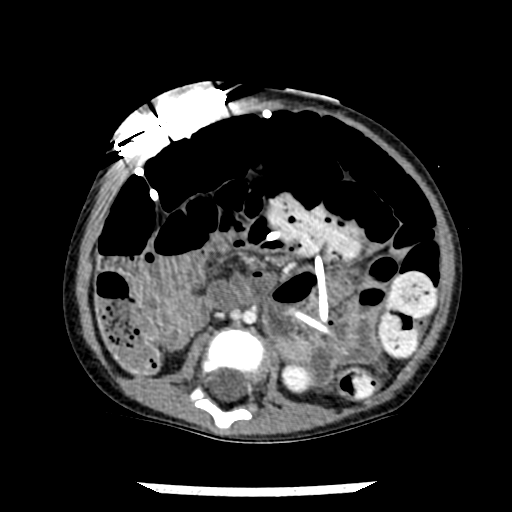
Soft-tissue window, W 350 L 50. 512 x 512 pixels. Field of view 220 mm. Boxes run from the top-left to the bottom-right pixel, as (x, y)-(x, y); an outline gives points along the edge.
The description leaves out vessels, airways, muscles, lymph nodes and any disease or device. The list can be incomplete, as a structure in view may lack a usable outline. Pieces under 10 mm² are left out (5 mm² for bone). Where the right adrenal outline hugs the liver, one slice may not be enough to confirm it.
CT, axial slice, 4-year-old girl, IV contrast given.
Structures:
Small bowel at outline (247, 112) (261, 114) (259, 165) (267, 189) (261, 218) (270, 229) (279, 233) (285, 247) (299, 258) (308, 260) (320, 256) (328, 264) (350, 265) (362, 258) (368, 244) (366, 234) (353, 217) (330, 210) (323, 201) (327, 192) (347, 175) (322, 142) (321, 118) (325, 113) (347, 121) (393, 155) (423, 189) (437, 217) (436, 234) (411, 244) (402, 255) (378, 312) (375, 336) (389, 360) (387, 367) (379, 371) (361, 363) (340, 365) (333, 373) (331, 389) (326, 394) (312, 392) (312, 374) (306, 366) (285, 362) (276, 354) (262, 329) (256, 304) (211, 311) (208, 325) (180, 349) (165, 355) (160, 349) (158, 331) (136, 292) (134, 275) (159, 221) (158, 194) (144, 174) (143, 162) (163, 146) (206, 124). Large bowel: outline (130, 172) (145, 178) (149, 195) (157, 207) (155, 229) (132, 276) (135, 295) (157, 333) (157, 348) (164, 358) (161, 369) (153, 376) (133, 375) (115, 361) (102, 339) (95, 314) (94, 251) (104, 216); outline (276, 108) (290, 111) (310, 109) (319, 114) (320, 144) (344, 173) (324, 192) (321, 204) (333, 214) (354, 220) (360, 227) (366, 243) (357, 260) (332, 263) (320, 254) (301, 257) (284, 243) (280, 231) (264, 220) (268, 184) (261, 159) (261, 120) (269, 118); (333, 366)-(384, 400); outline (428, 240) (438, 243) (441, 256) (441, 280) (435, 305) (411, 355) (402, 360) (393, 359) (385, 353) (378, 338) (379, 316) (404, 256) (414, 244). The left kidney is at (281, 364)-(311, 393). Bone at outline (197, 389) (202, 393) (203, 399) (207, 399) (222, 412) (231, 412) (237, 409) (245, 409) (251, 414) (251, 417) (249, 419) (235, 420) (225, 428) (219, 427) (216, 424) (213, 416) (209, 412) (195, 405) (196, 401) (192, 399) (191, 395); (204, 330)-(263, 371). Body surface (skin) at outline (193, 83) (210, 83) (236, 95) (265, 89) (288, 89) (327, 98) (392, 135) (412, 154) (431, 181) (459, 243) (459, 304) (449, 337) (435, 364) (413, 395) (391, 414) (346, 431) (300, 441) (223, 441) (163, 425) (133, 413) (109, 398) (80, 363) (64, 319) (63, 278) (72, 235) (86, 198) (112, 159) (120, 128) (127, 118) (160, 94).